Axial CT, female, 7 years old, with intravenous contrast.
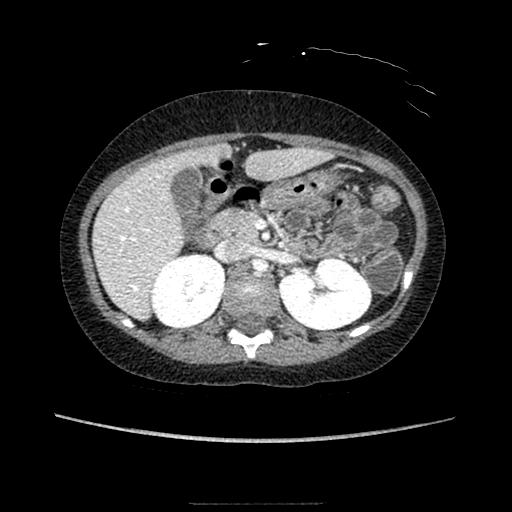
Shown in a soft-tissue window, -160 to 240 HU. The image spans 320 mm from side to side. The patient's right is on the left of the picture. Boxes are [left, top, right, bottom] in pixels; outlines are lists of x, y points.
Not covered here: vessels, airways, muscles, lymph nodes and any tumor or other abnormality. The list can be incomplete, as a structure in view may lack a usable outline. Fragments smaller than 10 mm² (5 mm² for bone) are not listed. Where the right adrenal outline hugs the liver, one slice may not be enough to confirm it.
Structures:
| Structure | Location |
|---|---|
| Spinal canal | [236, 314, 264, 333] |
| Liver | outline 218,143 227,143 231,147 225,159 212,165 183,164 168,177 166,192 179,222 182,244 155,270 149,285 150,316 145,321 140,320 120,309 102,283 92,244 97,214 109,194 144,166 173,154; [245, 148, 333, 181] |
| Gallbladder | [169, 165, 202, 218] |
| Stomach | [261, 171, 340, 209] |
| Pancreas | [214, 209, 258, 242] |
| Duodenum | [208, 221, 222, 240]; [229, 184, 259, 204] |
| Small intestine | outline 339,191 351,192 362,206 375,212 383,221 394,224 397,238 363,258 334,253 318,259 308,259 293,252 288,247 282,228 283,218 292,210 303,208 314,201 331,201 |
| Large intestine | outline 230,158 234,161 234,166 225,175 229,184 228,193 223,202 211,214 200,241 194,244 189,243 185,236 185,227 198,215 202,209 208,182 216,174 218,165; [361, 247, 402, 293]; [370, 185, 400, 211] |
| Right kidney | outline 196,254 213,259 223,270 224,284 219,302 208,317 194,325 187,327 167,325 158,318 152,306 152,291 156,277 171,260 |
| Left kidney | outline 328,258 346,262 361,275 369,288 370,301 364,313 346,325 332,329 310,328 296,320 284,305 279,291 280,282 293,273 304,273 312,277 316,274 319,263 |
| Skeleton | [123, 320, 132, 326]; outline 232,330 235,330 248,338 255,337 267,330 271,333 271,337 268,343 261,343 255,349 253,357 249,357 241,344 235,344 231,342 231,337 229,334; [350, 325, 369, 336]; [404, 272, 412, 287] |
| Outer skin contour | outline 231,89 295,92 348,108 385,133 410,158 437,200 445,232 445,254 437,291 410,341 390,361 367,375 296,388 194,386 151,381 133,375 107,359 84,333 70,308 60,271 60,230 68,202 88,168 122,130 150,110 190,94 |